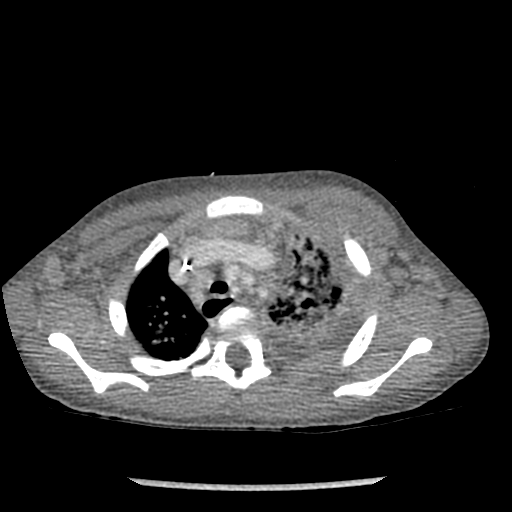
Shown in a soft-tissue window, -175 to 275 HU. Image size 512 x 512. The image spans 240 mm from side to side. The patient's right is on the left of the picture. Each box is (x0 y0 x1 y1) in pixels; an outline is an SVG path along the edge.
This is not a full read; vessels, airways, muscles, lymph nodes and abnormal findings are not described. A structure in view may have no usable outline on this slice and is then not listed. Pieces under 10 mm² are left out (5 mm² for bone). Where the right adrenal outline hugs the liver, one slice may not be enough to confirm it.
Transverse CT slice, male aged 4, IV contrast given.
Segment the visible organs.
The right lung is at outline M163 251L167 254V277L187 297L205 322L199 339L185 356L165 358L150 351L155 346L175 340L167 331V319L157 323L149 347H146L135 334L128 319V300L132 287L142 272Z. Thymus at outline M230 217H236L245 220L249 225L248 232L242 235L208 237L202 235L196 229L198 226L212 220Z. The esophagus is at outline M216 296H235L238 299V301L236 305L217 318L212 320L206 319L200 313V304L203 300Z. The spinal canal is at outline M236 343L242 344L249 354L250 362L245 367L234 368L231 367L226 361L227 348Z. Left lung: (320 266 327 275). Skeleton: outline M54 332H61L65 334L72 341L81 358L91 368L101 372L132 374L148 385L147 390L145 391L125 381H117L110 384L102 392L98 393L94 390L89 378L75 361L64 351L50 344L48 337Z; outline M111 300L117 301L123 306L126 317V325L123 335H119L114 330L111 324L109 318V303Z; outline M205 338L209 342V352L203 357L189 364L183 371H178L175 373L164 375H149L136 369L131 362V359L136 356L161 360L165 362L185 359L189 357L199 347Z; outline M160 233L164 235L168 243L159 249L144 265L137 270L135 266L139 257Z; outline M246 332L254 335L259 340L262 349L263 364L270 370L268 375L257 379L245 388L234 387L211 375L196 376L195 378L192 375L191 370L195 367L204 365L212 357L216 345L215 343L222 340L229 342L224 354L225 362L234 371V377L236 379L240 378L244 369L251 365V355L246 346L238 338H234H237Z; outline M227 196H243L247 198H252L261 203L262 210L260 213L241 212L223 214L214 217L208 216V205L216 200Z; outline M235 307L246 308L252 315L249 318H242V323H235L232 325L233 327L222 329L219 326V318Z; outline M418 337H425L430 340L432 343L431 347L424 353L414 354L410 356L394 370L372 394L366 396L356 394H343L336 396L334 394V392L343 385L367 381L387 372L399 361L405 353L408 346Z; outline M374 314L376 316V324L373 335L366 349L361 356L353 363L349 365H343V357L349 344L366 320Z; outline M347 239L354 240L365 253L370 267V272L367 275H364L359 272L348 257L344 243Z. The outer skin contour is at outline M307 169L346 174L379 192L476 298L487 321L488 342L482 359L469 374L431 401L402 413L350 426L277 431L178 429L109 420L73 411L38 387L16 344L1 301V289L22 266L88 211L122 190L163 178Z.